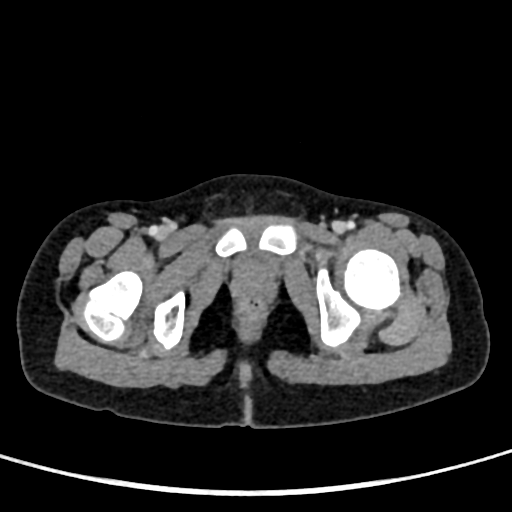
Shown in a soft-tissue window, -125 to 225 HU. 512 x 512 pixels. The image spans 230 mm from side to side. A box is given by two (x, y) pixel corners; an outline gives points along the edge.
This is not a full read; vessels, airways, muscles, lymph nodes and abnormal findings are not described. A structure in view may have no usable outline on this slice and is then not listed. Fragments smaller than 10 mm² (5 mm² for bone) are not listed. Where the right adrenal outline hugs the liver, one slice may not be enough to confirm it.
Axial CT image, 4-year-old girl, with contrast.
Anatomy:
| Organ or tissue | Where |
|---|---|
| Upper right femur | outline (127, 270) (139, 277) (142, 287) (141, 295) (134, 310) (124, 321) (125, 328) (123, 332) (113, 340) (104, 340) (97, 336) (86, 322) (84, 314) (88, 297) (93, 288); area 5.5 cm² |
| Bladder | (231, 249)-(278, 276); area 2.1 cm² |
| Rectum | (236, 294)-(269, 332); area 2.2 cm² |
| Upper left femur | outline (362, 250) (383, 252) (392, 259) (395, 265) (399, 279) (399, 296) (393, 303) (382, 309) (372, 309) (358, 303) (350, 296) (347, 290) (345, 281) (346, 266) (351, 257); area 5.4 cm² |
| Remaining bones | (154, 292)-(184, 348); (216, 229)-(246, 256); (259, 226)-(295, 254); outline (322, 269) (327, 272) (327, 277) (332, 289) (338, 292) (341, 298) (357, 312) (360, 319) (347, 339) (335, 346) (326, 344) (321, 338) (321, 317) (316, 286) (318, 273) |
| Body surface (skin) | outline (230, 174) (291, 178) (333, 193) (399, 206) (444, 228) (467, 256) (481, 291) (489, 332) (489, 354) (479, 377) (453, 395) (397, 415) (345, 427) (291, 432) (240, 428) (190, 431) (154, 427) (106, 413) (75, 409) (37, 390) (26, 377) (21, 364) (16, 312) (27, 270) (50, 231) (72, 212) (91, 204) (116, 199) (159, 198) |